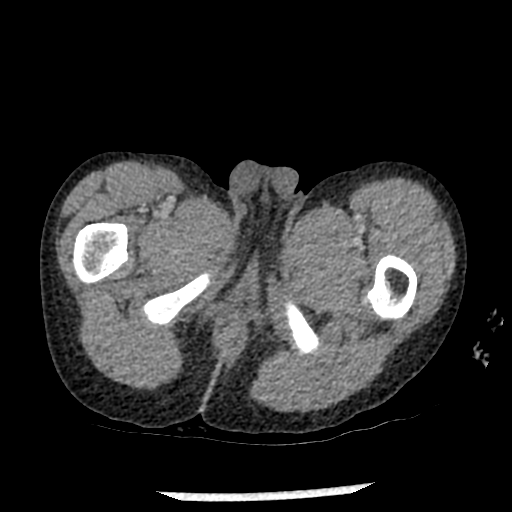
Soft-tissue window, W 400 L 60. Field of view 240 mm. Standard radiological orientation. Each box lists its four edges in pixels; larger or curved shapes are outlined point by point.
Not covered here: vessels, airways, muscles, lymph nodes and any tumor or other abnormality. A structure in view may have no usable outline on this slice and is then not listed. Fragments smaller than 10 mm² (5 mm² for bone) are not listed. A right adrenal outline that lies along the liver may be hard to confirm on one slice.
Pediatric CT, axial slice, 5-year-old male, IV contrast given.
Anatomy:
Right proximal femur: outline (93, 224) (121, 224) (125, 227) (125, 252) (127, 259) (106, 275) (93, 281) (85, 281) (80, 277) (76, 269) (75, 246) (79, 233) (86, 226)
Gonads (testes): left=231, top=161, right=260, bottom=193; left=271, top=168, right=297, bottom=196
Left proximal femur: left=368, top=256, right=415, bottom=317
Other bones: outline (202, 274) (208, 275) (208, 283) (206, 286) (194, 298) (183, 305) (168, 322) (155, 323) (148, 318) (143, 308) (150, 300) (174, 292); outline (288, 304) (292, 304) (299, 311) (317, 338) (318, 344) (314, 349) (308, 352) (301, 351) (293, 337) (293, 332) (289, 325) (289, 318) (287, 314)
Outer skin contour: outline (111, 151) (178, 156) (193, 162) (215, 178) (225, 177) (240, 160) (251, 158) (257, 163) (291, 166) (306, 184) (379, 161) (405, 162) (426, 170) (443, 184) (452, 197) (461, 218) (466, 244) (461, 300) (445, 338) (423, 368) (386, 401) (340, 425) (314, 433) (254, 435) (193, 426) (147, 428) (96, 413) (68, 390) (50, 355) (40, 293) (40, 244) (46, 215) (64, 181) (88, 159)